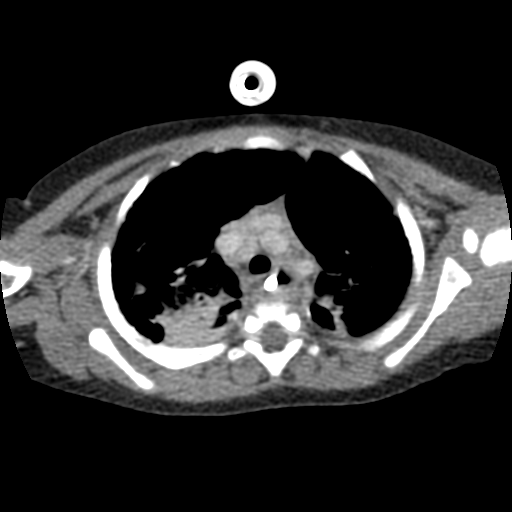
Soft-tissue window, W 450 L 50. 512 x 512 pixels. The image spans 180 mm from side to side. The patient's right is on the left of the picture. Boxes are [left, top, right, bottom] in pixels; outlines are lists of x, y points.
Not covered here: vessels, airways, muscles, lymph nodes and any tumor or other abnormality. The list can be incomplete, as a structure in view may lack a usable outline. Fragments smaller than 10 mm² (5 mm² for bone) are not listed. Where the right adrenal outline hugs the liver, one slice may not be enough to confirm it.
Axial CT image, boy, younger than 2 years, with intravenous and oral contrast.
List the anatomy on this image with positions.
Vertebral canal at [261, 324, 284, 350]. Right lung: outline 259,149 280,154 281,192 225,222 219,228 211,249 234,275 237,293 221,285 201,289 193,287 187,281 187,268 177,267 169,283 172,301 163,302 151,320 161,327 161,336 152,339 143,334 122,311 112,279 112,254 120,229 135,202 156,178 197,154. Left lung: outline 286,152 295,154 305,163 316,152 333,156 368,180 399,222 409,248 408,282 394,311 368,331 353,331 342,316 344,306 331,296 319,296 315,291 323,268 295,231 286,209 286,194 282,190 282,158; [311, 304, 330, 324]. The thymus is at outline 278,198 281,198 287,220 295,236 294,237 292,237 290,234 286,222 280,214 269,210 259,210 250,213 254,208 268,204. Esophagus at [253, 263, 296, 292]. Bone: [1, 260, 31, 296]; outline 95,328 101,328 104,330 120,355 136,372 143,375 152,382 153,386 151,388 145,389 140,387 108,356 95,349 90,344 89,335 90,332; outline 105,246 109,248 110,283 117,308 124,320 143,339 144,343 148,341 153,345 162,344 168,347 181,348 204,347 222,343 225,346 223,350 208,360 187,367 172,369 157,363 133,347 111,323 99,295 97,261 101,250; outline 144,176 148,177 145,186 132,201 123,216 119,220 118,213 122,202 137,181; outline 276,302 281,302 287,306 286,314 295,313 298,316 300,321 298,330 296,332 289,332 279,322 269,320 252,335 256,338 262,350 269,354 282,351 293,339 300,339 302,341 301,345 280,372 277,375 272,375 257,357 249,352 235,359 230,359 228,357 229,351 235,348 242,349 245,341 250,338 251,335 243,328 246,318 249,315 257,316 255,310 259,304; [245, 136, 282, 147]; [309, 346, 318, 354]; outline 350,150 353,151 363,162 372,175 372,179 342,159 341,156; outline 412,307 414,309 407,323 389,341 373,348 369,348 366,346 369,341 373,340 385,328 397,320; outline 447,257 454,260 469,275 471,282 458,291 446,309 434,318 423,335 400,361 391,367 387,366 385,364 386,358 404,346 428,317 436,298 440,276; outline 399,202 401,202 409,210 416,223 421,238 424,261 423,270 419,281 416,281 417,274 414,255 410,245 410,241 406,235 404,226 397,210; [463, 228, 478, 253]; [480, 227, 511, 266]. Body surface (skin): outline 247,113 333,116 400,126 437,138 494,167 503,199 510,208 511,267 499,333 484,361 452,369 406,391 367,403 282,407 219,416 160,415 137,411 56,389 31,376 16,344 6,305 1,298 0,242 8,200 24,196 57,166 121,132 172,120.